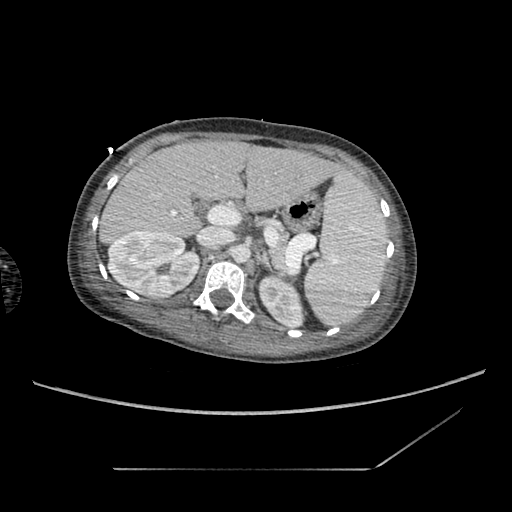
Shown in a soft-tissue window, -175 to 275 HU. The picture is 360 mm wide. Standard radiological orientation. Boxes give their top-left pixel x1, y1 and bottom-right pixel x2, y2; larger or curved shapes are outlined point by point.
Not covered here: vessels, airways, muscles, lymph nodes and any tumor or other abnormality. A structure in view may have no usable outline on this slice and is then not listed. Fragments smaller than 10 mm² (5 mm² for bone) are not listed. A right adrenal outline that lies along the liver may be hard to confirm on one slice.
CT, axial slice, girl aged 15, contrast-enhanced.
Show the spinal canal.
Outline [217, 290, 224, 290, 228, 292, 232, 297, 232, 302, 227, 306, 215, 305, 211, 300, 211, 295, 214, 291].
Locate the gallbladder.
At x1=191 y1=193 x2=205 y2=210.
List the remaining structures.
Liver: outline [195, 141, 238, 141, 292, 149, 337, 162, 343, 167, 299, 195, 259, 212, 249, 210, 243, 197, 207, 201, 195, 191, 189, 196, 189, 202, 202, 223, 195, 233, 182, 235, 158, 228, 139, 228, 110, 243, 103, 243, 99, 238, 100, 219, 123, 178, 151, 153, 167, 146]
Right kidney: outline [139, 230, 176, 235, 182, 239, 186, 252, 198, 256, 197, 271, 185, 287, 167, 297, 148, 297, 125, 287, 112, 276, 107, 263, 108, 248, 123, 236]
Pancreas: outline [258, 216, 276, 218, 283, 225, 287, 237, 284, 251, 284, 263, 289, 269, 287, 273, 283, 273, 274, 268, 270, 257, 271, 251, 276, 246, 278, 237, 277, 230, 271, 225, 256, 225, 255, 219]
Left kidney: outline [266, 277, 280, 278, 289, 283, 295, 289, 299, 298, 303, 318, 299, 326, 287, 326, 275, 319, 268, 311, 259, 293, 260, 283]
Left adrenal gland: x1=261 y1=249 x2=273 y2=273
Stomach: outline [312, 191, 316, 192, 321, 199, 322, 210, 319, 221, 313, 227, 305, 231, 290, 231, 282, 217, 283, 207, 299, 196]
Spleen: outline [342, 170, 352, 173, 368, 188, 381, 211, 386, 230, 385, 257, 379, 283, 363, 310, 342, 325, 328, 326, 314, 313, 303, 282, 308, 269, 320, 256, 319, 239, 326, 192, 333, 178]
Skeleton: x1=92 y1=217 x2=98 y2=229; x1=99 y1=264 x2=107 y2=278; x1=107 y1=175 x2=117 y2=189; x1=126 y1=290 x2=138 y2=299; outline [219, 262, 229, 262, 234, 264, 244, 274, 241, 301, 253, 314, 253, 317, 247, 323, 232, 313, 226, 311, 235, 301, 232, 293, 226, 288, 216, 288, 208, 294, 210, 301, 216, 310, 215, 313, 208, 309, 202, 309, 198, 304, 194, 303, 203, 291, 209, 269]; x1=288 y1=329 x2=301 y2=337; x1=327 y1=327 x2=339 y2=335; x1=371 y1=290 x2=379 y2=303; x1=380 y1=200 x2=389 y2=216; x1=386 y1=242 x2=393 y2=257
Outer skin contour: x1=1 y1=249 x2=21 y2=303; outline [215, 117, 249, 118, 333, 134, 366, 152, 387, 175, 411, 224, 417, 265, 411, 296, 403, 313, 378, 341, 355, 353, 320, 361, 258, 363, 200, 353, 148, 337, 98, 315, 80, 300, 68, 271, 68, 240, 78, 200, 90, 176, 113, 149, 146, 130, 178, 120]